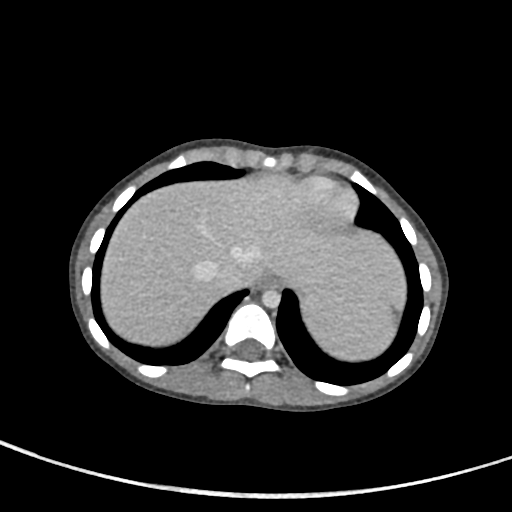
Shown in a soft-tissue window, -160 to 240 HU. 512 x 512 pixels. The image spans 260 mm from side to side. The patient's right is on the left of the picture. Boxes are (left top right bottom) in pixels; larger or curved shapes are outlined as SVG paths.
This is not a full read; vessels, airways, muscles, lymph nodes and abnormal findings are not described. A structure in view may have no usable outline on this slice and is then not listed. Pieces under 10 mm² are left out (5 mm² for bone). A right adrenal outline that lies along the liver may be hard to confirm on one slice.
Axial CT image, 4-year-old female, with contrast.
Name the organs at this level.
Spinal canal, right lung, left lung, heart, esophagus, liver and spleen.
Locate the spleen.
Outline M334 292L372 294L388 302L394 315V330L382 349L368 357L347 359L331 353L317 340L304 318L302 301L312 294Z.
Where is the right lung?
Outline M116 219L101 259L97 293L103 321L113 334L125 343L151 350L171 348L190 336L221 300L237 292L245 291V294L231 310L219 334L194 359L184 363H159L156 365L139 361L115 345L97 321L92 301L94 261L107 231Z; outline M199 162H214L222 166H228L234 170L241 171L242 173L237 177H226L223 179H189L186 181H174L172 183H167L150 189L141 194L136 199L132 200L135 194L143 186L162 174Z.
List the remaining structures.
Spinal canal: outline M247 340H253L261 345L262 353L259 358L254 360H248L240 357L237 354L238 345L241 342Z
Left lung: outline M356 186L374 196L399 223L417 263L421 310L409 346L393 364L376 377L341 385L315 379L298 367L278 334L276 321L284 292L290 290L297 301V313L305 333L324 356L336 362H373L396 341L408 303L406 268L396 248L383 233L358 223L362 202Z
Heart: outline M310 174L333 177L345 182L354 191L358 205L352 221L343 229L333 231L322 229L308 223L295 211L289 197L290 183L300 176Z
Esophagus: (256 275 276 289)
Liver: outline M276 174L291 176L286 189L287 199L295 214L309 226L331 233L368 231L388 245L403 275L405 299L401 308L394 307L386 296L369 291L304 292L268 268L248 284L243 281L239 268L229 264L222 267L215 277L219 297L182 338L161 344L141 343L122 336L114 329L102 304L103 265L118 224L137 201L155 190L175 184L236 181Z
Bones: (82 267 91 294); (89 319 108 347); (90 228 103 252); (113 187 134 211); (139 365 165 377); (169 156 185 167); outline M226 358L245 361L249 363L272 360L278 368L273 371H261L252 376H248L237 370L224 367L222 365V362Z; outline M249 304H254L260 307L270 321L274 334L273 344L270 348L266 347L253 337H246L232 345H229L226 342V334L230 321L240 308Z; (264 158 275 166); (316 382 346 395); (351 171 375 193); (388 354 411 376); (400 218 416 244); (418 307 430 334); (420 264 431 290)
Skin surface: outline M206 139L239 140L264 146H320L343 152L376 172L417 214L443 257L447 296L433 343L420 365L405 380L372 399L315 411L198 403L146 389L125 377L94 351L80 328L70 295V256L82 224L100 199L129 174L171 148Z